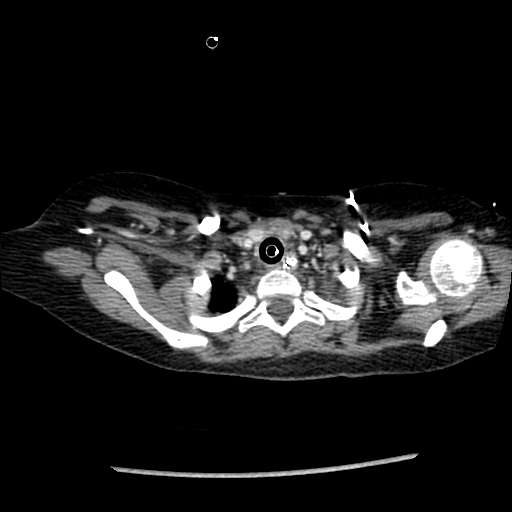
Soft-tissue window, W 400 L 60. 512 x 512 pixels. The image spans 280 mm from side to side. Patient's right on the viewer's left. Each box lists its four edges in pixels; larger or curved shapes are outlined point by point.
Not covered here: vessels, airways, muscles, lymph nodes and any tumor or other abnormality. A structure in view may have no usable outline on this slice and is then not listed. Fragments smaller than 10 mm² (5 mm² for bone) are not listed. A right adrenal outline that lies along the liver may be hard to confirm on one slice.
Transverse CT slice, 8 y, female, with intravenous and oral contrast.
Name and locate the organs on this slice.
[{"structure": "vertebral canal", "location": ["left=267, top=295, right=293, bottom=321"]},
{"structure": "right lung", "location": ["left=212, top=283, right=235, bottom=311"], "area": "area 1.6 cm²"},
{"structure": "esophagus", "location": ["left=281, top=253, right=298, bottom=272"]},
{"structure": "bone", "location": ["outline (110, 271) (115, 271) (121, 274) (129, 282) (140, 306) (155, 320) (171, 330) (202, 336) (207, 340) (206, 344) (191, 345) (180, 348) (171, 345) (163, 335) (142, 317) (116, 289) (107, 284) (104, 276)", "outline (247, 296) (252, 296) (255, 298) (255, 303) (253, 307) (241, 315) (230, 327) (220, 332) (212, 332) (199, 327) (194, 328) (192, 326) (193, 324) (191, 321) (191, 317) (193, 312) (202, 317) (215, 317) (231, 311) (239, 305)", "left=193, top=276, right=210, bottom=294", "left=197, top=215, right=219, bottom=234", "outline (305, 292) (313, 292) (323, 300) (344, 308) (355, 306) (354, 312) (346, 320) (332, 320) (324, 315) (324, 323) (322, 325) (313, 321) (303, 320) (285, 333) (281, 333) (261, 324) (253, 325) (244, 331) (240, 331) (240, 321) (247, 317) (263, 301) (266, 303) (265, 309) (267, 313) (280, 327) (283, 327) (294, 311) (293, 301) (297, 298) (304, 305) (306, 304) (304, 300)", "left=257, top=269, right=301, bottom=297", "left=338, top=268, right=359, bottom=286", "left=343, top=231, right=366, bottom=257", "left=396, top=272, right=435, bottom=304", "left=424, top=320, right=445, bottom=345", "left=430, top=240, right=481, bottom=296"]},
{"structure": "body surface (skin)", "location": ["outline (108, 172) (152, 174) (223, 193) (340, 194) (378, 182) (406, 181) (461, 194) (510, 221) (510, 300) (497, 337) (483, 353) (436, 371) (306, 381) (269, 381) (172, 371) (119, 353) (84, 337) (43, 309) (1, 288) (0, 272) (2, 232) (34, 220) (75, 183)"]}]